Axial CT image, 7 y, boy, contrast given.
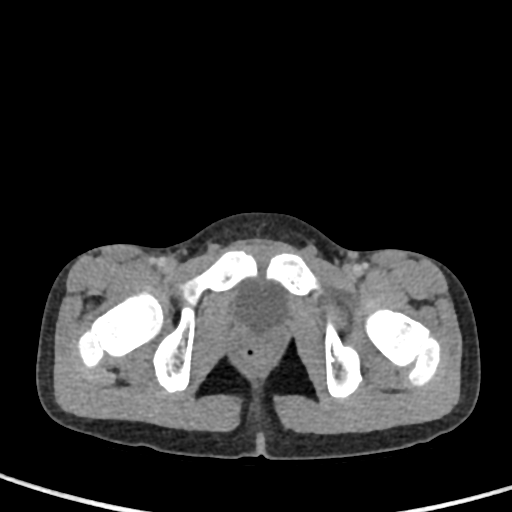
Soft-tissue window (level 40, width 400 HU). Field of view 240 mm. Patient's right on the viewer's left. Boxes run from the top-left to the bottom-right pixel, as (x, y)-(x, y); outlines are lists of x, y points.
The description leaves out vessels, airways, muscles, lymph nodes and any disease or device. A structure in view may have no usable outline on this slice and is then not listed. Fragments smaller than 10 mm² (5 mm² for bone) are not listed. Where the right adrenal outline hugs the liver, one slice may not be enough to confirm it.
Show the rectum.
At (238, 344)-(271, 373).
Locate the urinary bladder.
Outline (254, 275) (277, 281) (287, 290) (290, 298) (289, 311) (284, 323) (267, 335) (260, 336) (247, 332) (237, 323) (232, 313) (231, 300) (236, 286) (244, 278).
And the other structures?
- Right proximal femur: outline (139, 293) (150, 295) (161, 306) (162, 323) (159, 331) (127, 353) (115, 356) (104, 351) (95, 365) (85, 363) (79, 348) (82, 336) (91, 329) (92, 324) (99, 317)
- Left proximal femur: outline (377, 310) (390, 310) (408, 316) (424, 326) (428, 331) (428, 336) (438, 342) (437, 367) (424, 384) (415, 385) (409, 378) (410, 372) (416, 367) (417, 355) (409, 362) (399, 365) (386, 356) (368, 335) (366, 321)
- Other bones: (153, 307)-(194, 392); outline (232, 251) (242, 251) (251, 256) (256, 265) (256, 273) (254, 275) (243, 277) (225, 290) (216, 291) (207, 287) (201, 291) (193, 303) (190, 302) (185, 295) (186, 285) (209, 269) (224, 254); (267, 254)-(316, 295); (325, 324)-(361, 397)
- Skin surface: outline (251, 212) (292, 216) (349, 248) (408, 250) (446, 267) (457, 278) (470, 302) (479, 344) (479, 390) (465, 419) (439, 437) (403, 449) (354, 457) (290, 461) (217, 459) (163, 453) (92, 437) (52, 418) (38, 395) (36, 357) (46, 300) (62, 269) (77, 256) (94, 248) (110, 244) (173, 244) (218, 220)